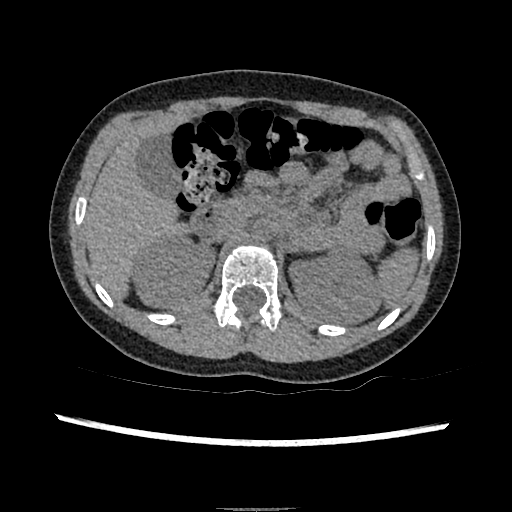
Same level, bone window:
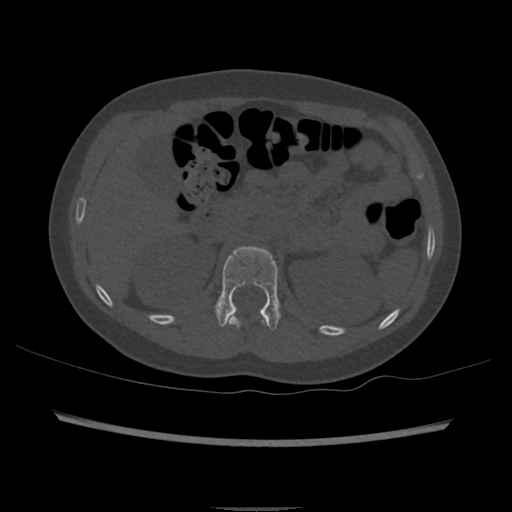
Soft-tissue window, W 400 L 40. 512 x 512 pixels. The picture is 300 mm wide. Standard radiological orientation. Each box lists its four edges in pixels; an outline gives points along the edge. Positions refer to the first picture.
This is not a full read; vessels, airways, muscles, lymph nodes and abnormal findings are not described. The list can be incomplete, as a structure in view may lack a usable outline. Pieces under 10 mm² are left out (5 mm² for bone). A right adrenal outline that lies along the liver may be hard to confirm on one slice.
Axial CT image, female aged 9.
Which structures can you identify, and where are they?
- Spinal canal: outline (245, 285) (255, 286) (264, 293) (265, 302) (260, 309) (248, 312) (242, 311) (235, 306) (233, 302) (233, 294) (239, 287)
- Liver: outline (163, 117) (186, 119) (168, 132) (150, 132) (140, 137) (133, 150) (133, 172) (141, 188) (154, 198) (173, 204) (177, 209) (175, 220) (189, 228) (184, 233) (156, 237) (141, 246) (131, 260) (127, 292) (125, 296) (118, 297) (102, 285) (89, 258) (86, 222) (90, 199) (98, 176) (118, 143) (136, 126)
- Gallbladder: outline (154, 133) (163, 134) (167, 138) (171, 160) (178, 173) (177, 191) (175, 196) (170, 200) (160, 199) (148, 192) (140, 184) (135, 171) (134, 160) (136, 147) (143, 137)
- Spleen: outline (404, 247) (413, 247) (419, 252) (417, 268) (405, 293) (393, 305) (387, 308) (384, 305) (382, 289) (378, 276) (378, 265) (392, 252)
- Pancreas: outline (238, 193) (254, 193) (262, 195) (265, 198) (266, 203) (256, 214) (247, 220) (240, 222) (232, 222) (229, 219) (229, 214) (223, 204) (223, 201) (231, 195)
- Duodenum: outline (207, 205) (218, 205) (224, 208) (226, 212) (226, 218) (221, 227) (217, 231) (210, 235) (201, 235) (196, 233) (192, 228) (191, 217) (195, 211); outline (272, 203) (282, 203) (287, 205) (291, 209) (291, 215) (284, 221) (277, 221) (273, 219) (265, 210) (266, 207)
- Small intestine: outline (367, 139) (398, 157) (400, 170) (411, 186) (408, 194) (391, 201) (373, 199) (363, 206) (364, 221) (369, 226) (380, 226) (385, 234) (384, 248) (373, 255) (361, 255) (348, 246) (320, 251) (301, 248) (285, 228) (301, 189) (286, 183) (266, 189) (244, 181) (248, 170) (276, 177) (286, 164) (295, 160) (303, 162) (314, 174) (328, 163) (323, 154) (342, 152) (347, 156)
- Large intestine: outline (250, 106) (271, 109) (289, 117) (309, 116) (355, 126) (364, 133) (364, 138) (350, 149) (293, 157) (281, 167) (268, 170) (255, 169) (241, 158) (241, 171) (231, 190) (214, 195) (193, 211) (182, 211) (176, 205) (180, 172) (172, 157) (172, 132) (178, 125) (195, 120) (206, 112) (220, 109) (235, 116); outline (407, 196) (413, 196) (419, 199) (422, 205) (422, 215) (417, 222) (416, 237) (414, 240) (407, 245) (400, 246) (394, 244) (389, 239) (378, 222) (371, 225) (366, 221) (365, 209) (367, 204) (373, 201) (391, 203)
- Right kidney: outline (169, 235) (185, 236) (197, 244) (210, 246) (215, 251) (215, 260) (204, 287) (194, 298) (174, 308) (153, 307) (144, 303) (136, 291) (132, 278) (132, 263) (144, 246)
- Left kidney: outline (341, 248) (356, 253) (370, 266) (377, 278) (381, 295) (380, 305) (375, 313) (350, 325) (324, 321) (306, 311) (296, 297) (288, 274) (288, 267) (295, 261) (312, 259)
- Bones: left=76, top=198, right=85, bottom=223; left=96, top=284, right=112, bottom=306; left=148, top=314, right=174, bottom=324; outline (241, 246) (263, 248) (270, 253) (275, 262) (277, 268) (276, 293) (280, 317) (274, 330) (261, 322) (263, 318) (259, 311) (266, 302) (266, 294) (258, 285) (238, 286) (233, 291) (231, 300) (236, 307) (234, 315) (240, 322) (239, 326) (228, 323) (222, 326) (218, 322) (215, 306) (222, 291) (224, 263) (228, 256); left=319, top=325, right=344, bottom=336; left=378, top=308, right=399, bottom=329; left=426, top=227, right=435, bottom=259
- Skin surface: outline (222, 70) (302, 74) (382, 94) (409, 109) (437, 148) (459, 209) (461, 241) (455, 276) (431, 321) (405, 347) (370, 371) (331, 383) (294, 384) (246, 375) (193, 377) (156, 369) (124, 354) (93, 330) (73, 307) (60, 282) (50, 248) (50, 209) (62, 167) (83, 130) (111, 101) (134, 88) (169, 78)